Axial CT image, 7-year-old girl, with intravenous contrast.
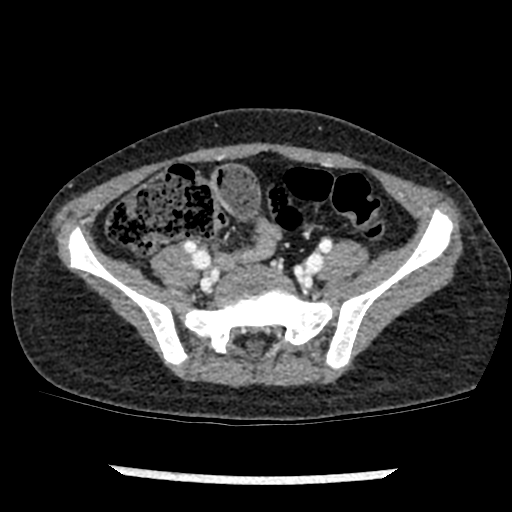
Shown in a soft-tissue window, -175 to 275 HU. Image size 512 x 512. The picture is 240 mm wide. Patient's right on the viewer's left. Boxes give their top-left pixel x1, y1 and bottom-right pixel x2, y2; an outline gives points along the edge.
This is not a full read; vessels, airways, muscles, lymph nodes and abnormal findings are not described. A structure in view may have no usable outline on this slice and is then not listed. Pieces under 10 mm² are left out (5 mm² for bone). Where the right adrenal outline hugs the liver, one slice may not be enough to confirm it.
Anatomy:
- Large intestine: outline [175, 162, 189, 164, 210, 184, 217, 204, 229, 220, 228, 224, 206, 239, 179, 239, 162, 244, 152, 255, 137, 255, 110, 242, 105, 233, 105, 221, 111, 208, 127, 193]; outline [298, 165, 326, 168, 334, 174, 353, 170, 362, 172, 371, 182, 373, 194, 382, 201, 382, 215, 385, 220, 382, 236, 376, 241, 368, 240, 346, 217, 337, 215, 328, 201, 324, 204, 313, 204, 296, 199, 280, 178, 285, 169]
- Small intestine: outline [227, 163, 243, 164, 255, 173, 261, 189, 260, 211, 265, 216, 268, 215, 265, 203, 267, 188, 270, 184, 279, 184, 303, 210, 306, 218, 305, 225, 298, 233, 285, 232, 281, 235, 269, 258, 245, 262, 231, 269, 224, 269, 214, 260, 212, 246, 219, 242, 225, 253, 235, 252, 247, 243, 251, 228, 225, 210, 216, 195, 212, 173]
- Bones: outline [77, 227, 96, 259, 112, 276, 137, 293, 157, 301, 169, 309, 176, 335, 186, 355, 184, 360, 174, 364, 165, 359, 145, 312, 121, 289, 100, 276, 70, 265, 68, 243, 71, 233]; outline [273, 290, 287, 293, 304, 302, 325, 302, 332, 309, 332, 316, 315, 335, 298, 345, 285, 339, 286, 327, 281, 324, 234, 326, 229, 331, 224, 353, 216, 351, 208, 335, 199, 335, 185, 324, 185, 316, 192, 310, 216, 311]; outline [436, 209, 446, 215, 452, 223, 449, 241, 445, 248, 437, 257, 393, 283, 370, 304, 357, 329, 347, 363, 338, 368, 329, 365, 326, 357, 337, 329, 339, 312, 343, 303, 377, 287, 408, 260, 420, 242]
- Skin surface: outline [235, 108, 290, 108, 340, 118, 421, 157, 461, 187, 510, 261, 511, 268, 510, 301, 487, 362, 470, 388, 451, 397, 397, 409, 303, 423, 276, 423, 184, 417, 126, 409, 66, 392, 37, 371, 16, 333, 11, 290, 19, 252, 51, 200, 71, 179, 114, 152, 176, 124]